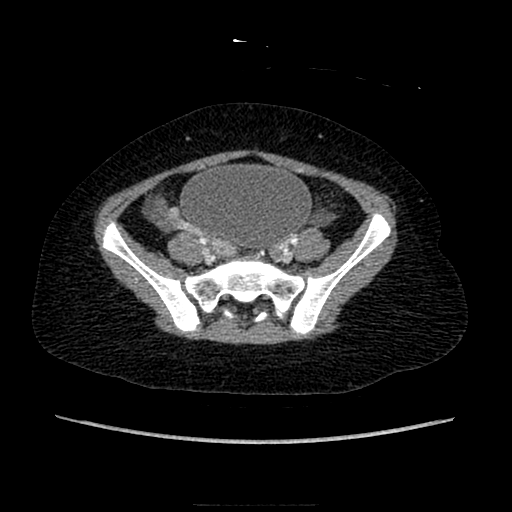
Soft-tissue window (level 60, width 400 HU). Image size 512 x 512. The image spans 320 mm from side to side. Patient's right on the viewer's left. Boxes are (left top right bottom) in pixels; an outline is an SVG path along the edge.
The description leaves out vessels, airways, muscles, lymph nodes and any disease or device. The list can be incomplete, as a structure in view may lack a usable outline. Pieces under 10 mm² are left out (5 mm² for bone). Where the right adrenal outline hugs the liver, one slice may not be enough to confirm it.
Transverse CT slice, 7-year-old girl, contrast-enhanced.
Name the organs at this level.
Small intestine, large intestine and urinary bladder.
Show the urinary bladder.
Outline M230 164L266 165L298 177L310 195V210L305 222L277 243L259 247L244 246L212 235L189 222L180 206L186 183L203 171Z; 33.4 cm².
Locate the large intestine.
At (211 238 239 258); 1.6 cm².
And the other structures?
- Small intestine: outline M161 196H168L175 201L180 215L192 227L190 230L175 229L168 226L164 222L158 212L157 207L158 199Z; 2.7 cm²
- Bones: outline M111 223L115 225L127 247L143 264L162 277L179 281L181 290L196 310L199 322L193 330L184 331L180 329L175 324L169 310L154 287L132 265L103 246L106 229Z; outline M232 261H258L269 264L285 274L299 276L304 282L303 288L291 300L289 307L281 316L277 314L274 302L265 293H260L250 301H243L230 293H225L219 296L210 311H205L199 301L187 290L186 278L199 276Z; (224 310 237 319); (255 312 266 321); outline M376 214H379L386 221L390 232L339 279L326 298L313 327L305 333L297 332L291 326V321L295 307L305 293L307 279L309 277H323L339 269L358 248L372 218Z
- Skin surface: outline M227 102L290 106L329 118L377 143L420 182L437 210L441 249L459 277L467 305L465 331L447 354L426 366L397 373L349 393L232 395L139 387L65 363L42 347L32 326V300L44 238L63 201L95 168L135 138L198 108Z